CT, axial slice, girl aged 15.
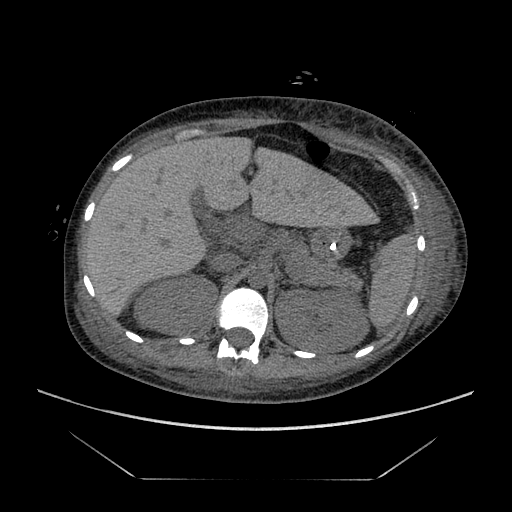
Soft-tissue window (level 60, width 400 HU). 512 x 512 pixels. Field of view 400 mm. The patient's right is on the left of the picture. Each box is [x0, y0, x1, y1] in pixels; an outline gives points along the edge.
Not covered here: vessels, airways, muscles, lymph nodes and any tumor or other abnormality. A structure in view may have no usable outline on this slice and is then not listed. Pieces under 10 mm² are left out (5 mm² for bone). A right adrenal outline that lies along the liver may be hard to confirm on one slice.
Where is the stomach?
At [310, 227, 351, 261]; 7.4 cm².
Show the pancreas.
Outline 281,228 290,230 320,262 340,266 355,273 363,280 362,288 359,291 355,291 339,286 309,286 292,279 286,271 280,247 274,237 274,232; 15.1 cm².
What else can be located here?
- Spinal canal: [227, 327, 253, 347]
- Liver: outline 220,137 251,140 249,160 240,172 247,185 257,175 255,151 258,148 277,150 314,166 351,188 371,207 379,221 351,225 273,223 252,215 250,193 236,207 216,209 208,203 203,187 198,184 188,197 188,203 197,230 206,244 200,261 183,273 143,282 129,296 120,312 110,315 100,304 88,261 89,234 100,200 114,179 145,154 171,144; 143.5 cm²
- Gallbladder: [190, 187, 206, 214]; 2.1 cm²
- Spleen: outline 405,234 411,234 416,241 416,262 413,277 405,299 394,318 387,325 379,326 370,317 371,288 376,259 387,242; 18.9 cm²
- Large intestine: [304, 139, 331, 164]; 3.5 cm²
- Right kidney: outline 187,276 208,278 217,288 215,302 200,325 182,335 169,335 147,329 136,322 132,307 134,298 140,290 154,282; 24.1 cm²
- Left kidney: outline 291,289 337,290 354,294 365,311 367,333 353,347 337,352 312,352 292,345 282,336 274,312 277,297; 30.8 cm²
- Bones: [84, 277, 93, 294]; [85, 204, 93, 219]; [113, 156, 129, 169]; [127, 332, 141, 341]; [180, 338, 193, 343]; outline 239,288 248,288 256,292 262,298 267,311 267,322 258,343 257,361 255,363 245,357 220,357 218,355 222,340 225,340 238,355 242,351 248,350 255,340 253,333 246,327 238,325 227,329 220,324 221,305 224,298; [296, 351, 313, 357]; [356, 346, 372, 356]; [407, 298, 417, 314]; [418, 237, 424, 249]
- Skin surface: outline 242,96 287,96 338,102 391,123 423,152 435,168 463,223 467,242 465,276 457,299 445,318 384,371 357,387 329,397 296,403 228,403 165,391 99,363 77,342 66,318 66,223 98,163 125,135 163,112 193,102